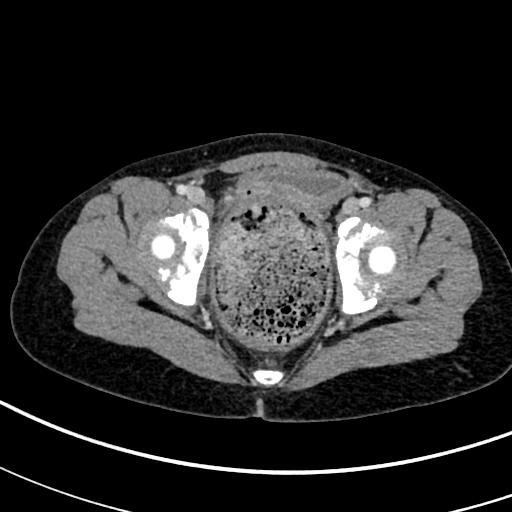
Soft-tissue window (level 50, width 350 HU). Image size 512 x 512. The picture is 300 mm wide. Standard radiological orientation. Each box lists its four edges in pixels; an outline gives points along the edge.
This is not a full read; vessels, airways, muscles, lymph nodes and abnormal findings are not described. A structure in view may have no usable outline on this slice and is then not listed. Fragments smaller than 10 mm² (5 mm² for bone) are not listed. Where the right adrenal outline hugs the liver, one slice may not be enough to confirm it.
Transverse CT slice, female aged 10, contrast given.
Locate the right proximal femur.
At left=151, top=234, right=175, bottom=260.
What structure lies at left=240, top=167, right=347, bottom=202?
Urinary bladder.
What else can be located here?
Rectum: outline (254, 188) (279, 192) (308, 207) (324, 226) (328, 239) (333, 284) (331, 304) (314, 332) (301, 344) (285, 351) (254, 349) (231, 337) (218, 323) (210, 300) (209, 261) (214, 238) (232, 203) (244, 191)
Left proximal femur: left=368, top=245, right=396, bottom=275
Other bones: left=159, top=269, right=169, bottom=279; outline (194, 208) (207, 216) (208, 245) (196, 285) (195, 300) (192, 304) (186, 305) (173, 300) (168, 295) (171, 289) (170, 281) (177, 277) (178, 266) (183, 266) (186, 273) (189, 271) (183, 259) (186, 242) (182, 239) (179, 230) (165, 223) (164, 220) (168, 217) (182, 214) (184, 220) (188, 216) (192, 225) (197, 228) (199, 226) (192, 211); left=254, top=370, right=281, bottom=383; outline (352, 217) (358, 218) (359, 221) (348, 231) (344, 237) (346, 240) (359, 233) (365, 224) (371, 227) (374, 226) (382, 231) (366, 240) (355, 257) (361, 283) (356, 281) (354, 285) (361, 292) (365, 300) (372, 297) (376, 299) (375, 304) (371, 308) (357, 313) (347, 313) (343, 310) (343, 291) (336, 257) (336, 249) (340, 239) (338, 228) (341, 223)
Skin surface: outline (261, 132) (318, 138) (397, 164) (431, 181) (472, 211) (510, 257) (510, 372) (477, 391) (423, 407) (344, 421) (274, 423) (261, 419) (188, 417) (138, 405) (54, 373) (23, 351) (12, 330) (12, 293) (28, 248) (60, 208) (111, 173) (138, 160) (231, 136)